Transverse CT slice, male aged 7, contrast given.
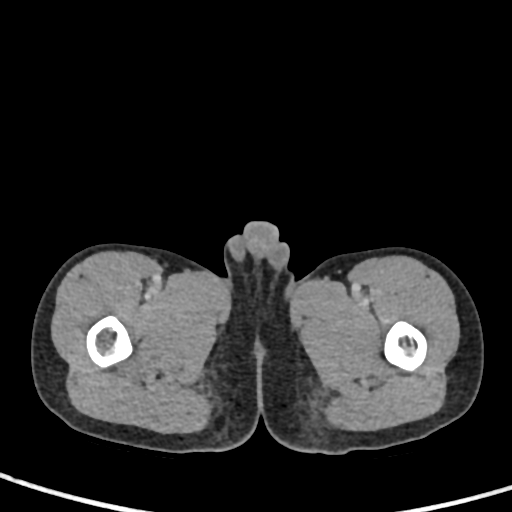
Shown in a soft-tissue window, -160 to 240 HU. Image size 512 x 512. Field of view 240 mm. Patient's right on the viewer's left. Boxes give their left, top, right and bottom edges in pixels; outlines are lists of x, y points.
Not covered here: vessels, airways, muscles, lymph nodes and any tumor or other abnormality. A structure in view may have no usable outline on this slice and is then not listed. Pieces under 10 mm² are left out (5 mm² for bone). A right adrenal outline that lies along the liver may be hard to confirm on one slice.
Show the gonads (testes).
At left=228, top=236, right=244, bottom=260; left=268, top=244, right=287, bottom=269; 1.6 cm².
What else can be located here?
Bones: left=86, top=316, right=132, bottom=367; left=384, top=321, right=426, bottom=370
Skin surface: outline (257, 222) (268, 224) (277, 231) (293, 265) (301, 271) (341, 254) (387, 247) (424, 252) (449, 268) (473, 301) (483, 339) (481, 380) (465, 412) (426, 437) (386, 449) (339, 455) (314, 454) (291, 449) (264, 433) (258, 433) (236, 447) (220, 452) (168, 453) (86, 435) (66, 424) (46, 406) (32, 375) (32, 328) (44, 291) (68, 259) (99, 244) (133, 244) (174, 252) (212, 267) (222, 259) (224, 242)